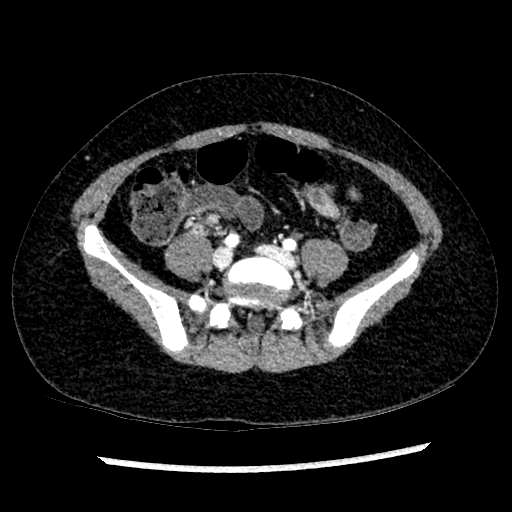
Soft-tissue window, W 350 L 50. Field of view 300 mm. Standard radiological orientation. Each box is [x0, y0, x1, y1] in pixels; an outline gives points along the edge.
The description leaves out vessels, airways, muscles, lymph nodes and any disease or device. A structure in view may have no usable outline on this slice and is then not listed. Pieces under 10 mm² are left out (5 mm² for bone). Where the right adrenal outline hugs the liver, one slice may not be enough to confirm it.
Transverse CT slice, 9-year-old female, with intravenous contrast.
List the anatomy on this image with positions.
The large bowel is at outline 167,163 189,171 188,202 184,217 170,240 163,245 150,245 141,241 130,226 132,218 130,186 135,174 143,166 150,165 161,169; outline 269,136 287,138 299,147 311,147 316,150 326,162 323,175 312,183 296,182 285,175 265,172 252,159 232,182 225,185 211,185 197,174 194,155 198,147 223,139 238,138 247,144 251,153 261,139; [337, 205, 374, 251]. The small bowel is at outline 203,185 216,188 228,187 238,194 248,195 256,199 263,209 263,220 261,224 256,229 250,231 246,229 237,218 224,218 217,209 206,209 200,213 188,215 186,212 191,196 190,191 193,188; [300, 183, 338, 220]; [346, 185, 364, 202]. The bone is at outline 91,225 97,229 109,252 128,273 145,285 166,294 175,301 187,341 180,350 171,350 162,343 160,329 144,295 115,266 89,254 84,249 85,229; [189, 295, 205, 311]; [210, 303, 230, 327]; [228, 258, 292, 289]; [230, 297, 257, 304]; [280, 309, 301, 329]; outline 413,253 417,256 417,265 415,269 408,276 393,284 366,310 349,341 340,346 333,345 329,340 329,336 334,328 336,314 342,305 350,298 387,278. Body surface (skin) at outline 237,72 304,76 355,94 397,123 462,193 491,248 498,300 495,320 485,346 455,383 404,407 347,421 293,427 235,423 161,424 101,411 70,399 55,390 34,367 16,329 12,309 12,272 26,226 51,181 102,128 143,98 186,80.